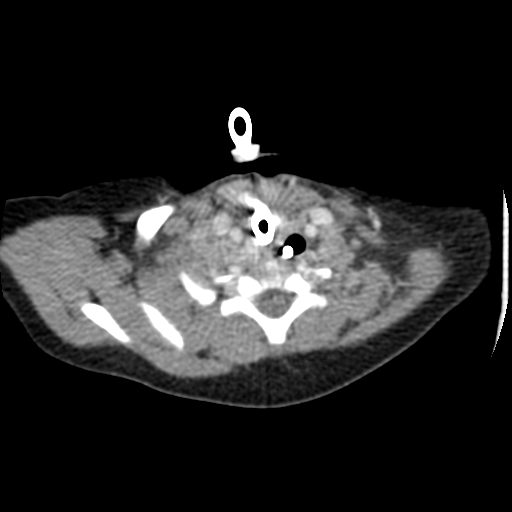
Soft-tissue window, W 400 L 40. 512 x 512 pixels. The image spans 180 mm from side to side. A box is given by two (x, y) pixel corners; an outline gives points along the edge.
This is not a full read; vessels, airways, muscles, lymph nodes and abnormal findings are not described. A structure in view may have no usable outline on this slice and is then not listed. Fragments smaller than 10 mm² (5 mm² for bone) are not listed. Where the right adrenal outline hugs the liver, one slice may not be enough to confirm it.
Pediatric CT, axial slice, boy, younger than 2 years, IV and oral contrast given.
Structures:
| Structure | Location |
|---|---|
| Spinal canal | (262, 291)-(285, 317) |
| Esophagus | (269, 231)-(308, 260) |
| Bones | (82, 303)-(129, 341); (137, 206)-(172, 239); outline (143, 303) (155, 308) (179, 333) (183, 342) (180, 348) (164, 337) (152, 324) (142, 306); (181, 273)-(214, 304); (219, 276)-(229, 281); outline (270, 271) (276, 271) (283, 277) (285, 281) (283, 287) (263, 289) (260, 285) (260, 291) (254, 294) (250, 301) (266, 317) (280, 318) (291, 307) (298, 295) (294, 290) (291, 290) (287, 283) (294, 276) (297, 276) (306, 285) (310, 285) (309, 291) (311, 293) (323, 297) (325, 300) (324, 305) (310, 306) (295, 317) (289, 324) (284, 340) (281, 343) (271, 342) (263, 328) (247, 314) (235, 311) (224, 315) (221, 312) (222, 303) (239, 294) (237, 289) (239, 278) (247, 277) (259, 284); (314, 267)-(331, 278) |
| Skin surface | outline (247, 172) (263, 175) (290, 173) (395, 196) (481, 208) (489, 220) (492, 236) (489, 274) (470, 296) (423, 337) (385, 364) (322, 397) (272, 408) (238, 407) (178, 397) (129, 379) (70, 365) (41, 350) (6, 302) (0, 270) (0, 241) (4, 212) (10, 199) (59, 195) (101, 181) (158, 174) (176, 185) (179, 199) (185, 203) (212, 180) |